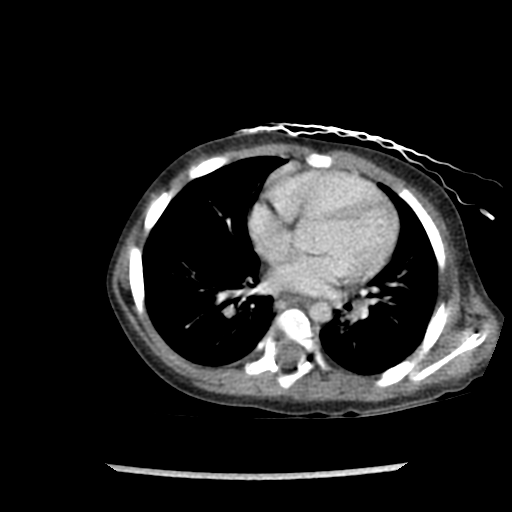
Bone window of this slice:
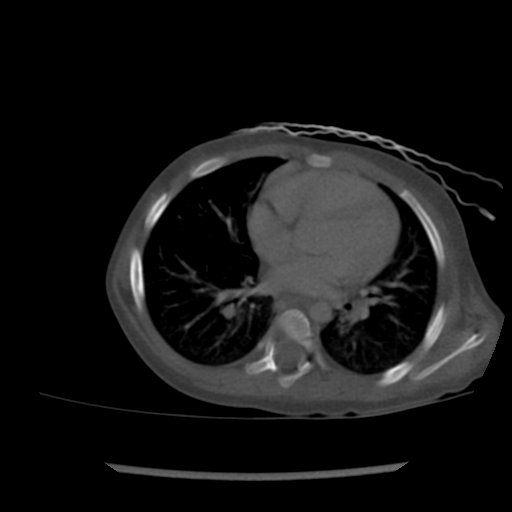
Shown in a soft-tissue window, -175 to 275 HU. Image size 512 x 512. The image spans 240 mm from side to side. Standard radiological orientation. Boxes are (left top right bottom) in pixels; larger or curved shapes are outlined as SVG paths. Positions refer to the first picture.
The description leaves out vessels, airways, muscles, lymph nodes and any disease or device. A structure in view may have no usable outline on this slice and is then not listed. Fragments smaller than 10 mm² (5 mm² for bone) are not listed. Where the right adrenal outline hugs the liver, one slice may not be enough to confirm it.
CT, axial slice, male, 2 years old, IV contrast given.
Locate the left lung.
Outline M387 190L411 209L429 241L436 266L435 297L423 336L413 350L382 371L359 373L329 355L320 333L335 319L339 333L345 334L370 315L372 306L381 303L396 306L394 297L384 294L381 286L411 289L401 279L409 271L405 264L391 280H374L394 259L402 230L398 209Z; about 18.9 cm² on this slice.
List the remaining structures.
Spinal canal: (276 344 301 367)
Right lung: outline M260 156L280 158L283 162L263 174L249 193L252 195L257 191L245 215L251 248L259 260L257 276L246 275L239 287L218 289L207 285L195 291H210L213 297L211 304L218 307L227 320H234L231 335L245 315L251 320L254 309L260 307L252 299L269 297L268 325L255 345L241 357L218 365L197 363L176 351L159 333L150 317L145 298L144 248L168 205L190 182L239 160Z with a hole M212 204L225 215H230L233 218L232 228L236 232L234 237L229 234L225 223L211 207Z with a hole M181 260L196 271V282L184 277L187 270Z; about 38.1 cm² on this slice
Heart: outline M311 170H340L365 178L388 198L395 209L398 230L393 249L385 264L360 285L319 293L292 289L268 269L252 243L249 220L264 190L287 176Z; about 32.0 cm² on this slice
Esophagus: (285 294 309 305)
Skeleton: (129 249 143 311); (145 193 171 228); (190 157 225 177); outline M269 337L275 343L274 361L277 366V369L275 371L266 370L258 374H248L246 372V366L253 362H256L265 354V346L263 345L259 347V344L264 342Z; outline M291 309H296L300 311L309 322V328L311 333L309 339L312 341L313 345L311 349H307L298 341L290 337L279 323L278 318L281 314L286 310Z; outline M302 359L303 363L308 362L311 364V367L289 386L283 387L279 383L278 379L284 376L295 374L299 370L298 365Z; (308 154 331 167); (316 352 326 370); (378 362 411 386); outline M405 189L421 205L436 227L443 245V251L445 256L443 265L440 264L428 234L418 215L409 203L400 195V193Z; outline M485 332L486 335L484 339L475 347L470 350L464 351L462 354L460 353L454 356L424 378L420 380L415 379L422 370L449 355L460 346L462 343V339L466 337L465 333H467L468 337L472 334H479L478 337L480 338Z; outline M441 306H443L444 309L449 312L446 321L434 343L426 352L421 354L420 352L423 349L428 326L432 318Z
Outer skin contour: outline M266 124L385 150L409 160L444 188L461 219L479 277L499 313V330L491 354L481 372L469 384L429 403L390 413L289 417L193 397L165 381L140 356L116 317L107 285L110 260L126 222L150 185L180 156L204 143Z